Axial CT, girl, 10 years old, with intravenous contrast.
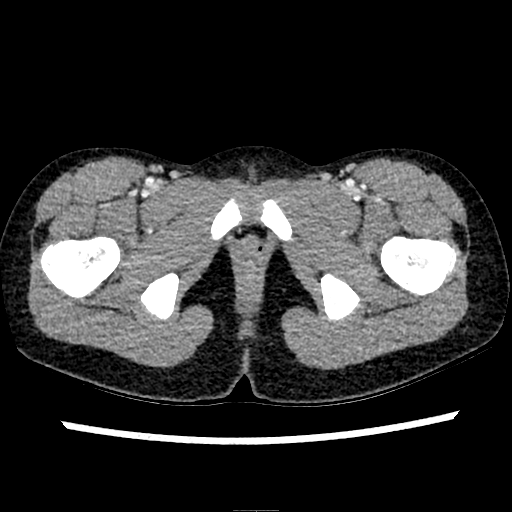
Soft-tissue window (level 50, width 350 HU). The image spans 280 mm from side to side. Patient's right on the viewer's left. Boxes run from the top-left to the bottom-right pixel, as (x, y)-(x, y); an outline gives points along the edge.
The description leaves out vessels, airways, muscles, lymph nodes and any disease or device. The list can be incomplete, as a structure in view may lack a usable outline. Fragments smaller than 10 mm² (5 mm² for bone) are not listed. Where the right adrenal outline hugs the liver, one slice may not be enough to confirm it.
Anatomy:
| Structure | Location |
|---|---|
| Right proximal femur | outline (99, 236) (112, 238) (116, 242) (120, 253) (118, 264) (86, 295) (81, 297) (68, 295) (53, 284) (42, 268) (40, 260) (43, 252) (49, 245) (57, 242) (88, 240) |
| Left proximal femur | outline (396, 236) (403, 236) (411, 240) (432, 239) (452, 246) (454, 250) (453, 266) (440, 285) (428, 293) (417, 293) (403, 287) (385, 272) (380, 263) (381, 249) (386, 241) |
| Other bones | (140, 273)-(178, 318); outline (232, 199) (238, 207) (241, 219) (236, 225) (229, 229) (221, 237) (215, 239) (212, 237) (211, 225) (214, 218) (221, 209); outline (267, 200) (273, 200) (289, 222) (292, 230) (289, 239) (284, 240) (279, 237) (260, 219) (264, 208) (263, 204); (320, 274)-(359, 319) |
| Skin surface | outline (242, 146) (275, 148) (311, 163) (326, 163) (368, 150) (406, 148) (433, 154) (457, 168) (484, 201) (510, 265) (510, 299) (494, 336) (477, 350) (419, 381) (374, 397) (320, 406) (278, 405) (261, 399) (246, 387) (239, 387) (218, 399) (195, 403) (141, 401) (43, 369) (22, 353) (1, 299) (1, 228) (25, 187) (45, 166) (60, 156) (86, 148) (129, 148) (176, 162) (193, 162) |